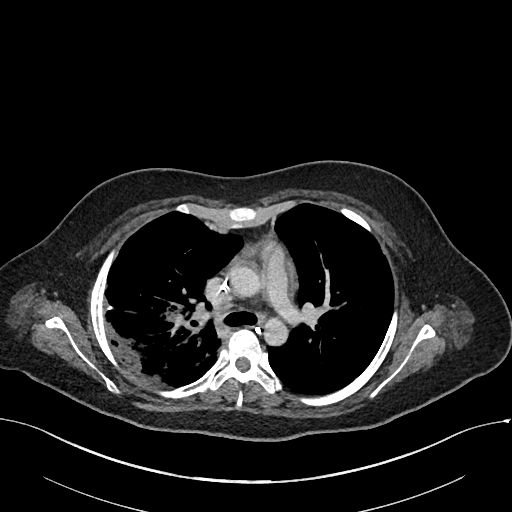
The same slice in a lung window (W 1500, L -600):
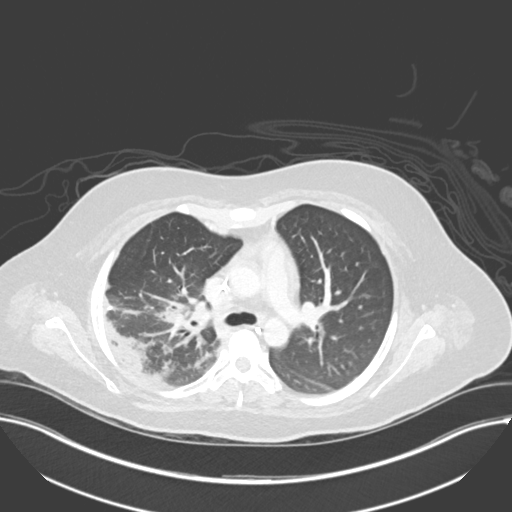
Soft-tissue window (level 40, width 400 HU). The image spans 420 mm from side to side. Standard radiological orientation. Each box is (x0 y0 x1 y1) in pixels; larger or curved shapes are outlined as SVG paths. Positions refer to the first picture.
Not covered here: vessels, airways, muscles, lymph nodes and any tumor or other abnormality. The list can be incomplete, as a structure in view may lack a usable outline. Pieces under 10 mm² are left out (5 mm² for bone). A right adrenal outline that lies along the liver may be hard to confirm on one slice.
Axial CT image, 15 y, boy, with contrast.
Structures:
- Right lung: outline M170 212L189 214L212 232L223 236L231 234L242 240L239 250L206 279L201 292L204 300L189 297L183 287L179 294L186 301L180 303L165 299L167 304L156 314L170 324L166 330L170 338L188 333L177 346L196 336L195 346L198 348L203 341L200 331L210 323L219 341L214 350V361L200 377L184 385L166 382L163 378L165 371H147L144 368L145 350L153 342L144 343L121 335L106 316L108 311L116 309L108 300L106 291L108 274L120 250L142 227Z with a hole M124 309H132L138 313L129 314L124 312Z with a hole M206 352L211 355L196 367L195 363Z with a hole M166 361L169 362L167 371L163 369Z; 87.6 cm²
- Heart: outline M274 238H278L288 250L297 275L296 295L299 317L293 326L288 324L259 292L243 300L236 298L228 281L230 268L247 262Z; 24.5 cm²
- Spinal canal: (235 357 249 372)
- Esophagus: (248 324 263 338); 1.1 cm²
- Left lung: outline M300 204L332 210L366 230L379 245L393 281L391 318L375 354L347 384L327 393L295 391L275 373L268 360L269 348L283 346L295 328L304 325L314 332L322 315L346 303L330 304V270L323 262L325 283L322 302L315 305L311 301L300 303L298 299V270L275 227L283 214Z; 104.8 cm²
- Bones: outline M53 317H58L63 322L72 341L79 351L116 387L119 393H115L108 388L104 378L95 369H92V366L76 351L70 338L61 328H49L45 324L47 320Z; outline M112 253L111 261L105 277V285L102 294L101 307L105 339L115 363H113L108 358L100 346L94 331L91 316L92 291L104 263Z; outline M241 330L251 332L256 338L261 352L267 355V363L274 376L259 363L257 367L273 381L274 391L272 393L253 379L241 382L234 377H229L215 389L207 387L203 391L181 397H169L162 394V392H170L187 386L201 378L215 364L222 350L228 351L230 349L228 346L230 338L234 333Z with a hole M242 355L250 361V368L243 373L235 366V360Z with a hole M224 365L226 367L215 377L214 373Z; (178 205 187 212); (230 209 254 220); (238 392 242 405); (276 380 280 389); outline M395 314L396 326L391 344L376 370L358 389L342 399L322 405L308 404L302 400H313L327 397L342 390L352 383L369 366L377 354L384 341L386 333Z; outline M343 209L349 210L357 214L366 222L369 226V229L345 215L342 212Z; outline M426 324L432 328L435 333L434 335L432 337L420 340L413 347V351L400 369L373 396L371 395L385 380L390 377L400 367L408 355L420 330Z
- Skin surface: outline M319 160H344L380 168L406 182L423 198L453 245L491 281L510 309L511 349L496 367L454 391L377 427L314 433L282 441H239L215 435L143 429L101 415L19 371L0 368L1 264L45 238L74 205L99 184L145 168H177L218 177H248Z